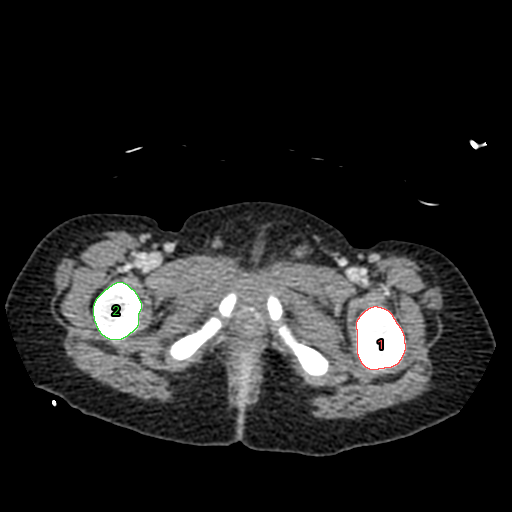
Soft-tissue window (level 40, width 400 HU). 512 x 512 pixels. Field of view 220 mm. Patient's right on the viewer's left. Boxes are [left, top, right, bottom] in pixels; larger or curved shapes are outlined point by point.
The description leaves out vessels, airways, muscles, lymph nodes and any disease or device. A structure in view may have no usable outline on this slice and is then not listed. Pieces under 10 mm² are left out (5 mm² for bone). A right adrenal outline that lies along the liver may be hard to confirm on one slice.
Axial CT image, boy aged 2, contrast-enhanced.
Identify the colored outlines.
1: left proximal femur
2: right proximal femur
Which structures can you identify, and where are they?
- Right proximal femur: [93, 282, 141, 339]
- Left proximal femur: outline 373,306 388,310 404,335 404,353 399,362 391,367 369,369 361,363 357,354 356,321 365,310
- Other bones: outline 212,318 218,319 221,325 189,357 184,359 176,359 170,353 171,347 176,342 186,336 197,332; [219, 294, 235, 316]; [267, 296, 281, 320]; outline 283,326 286,328 291,337 298,344 302,344 313,349 327,361 327,369 324,373 320,375 312,375 302,367 298,357 279,332 279,329
- Skin surface: outline 252,201 284,204 309,212 337,229 354,248 368,249 384,241 412,242 439,252 459,270 485,314 492,347 475,386 453,414 406,437 314,456 263,451 240,445 192,445 150,437 88,415 49,393 35,381 14,338 6,300 28,257 51,230 78,216 117,213 151,219 163,231 175,233 187,219 199,212